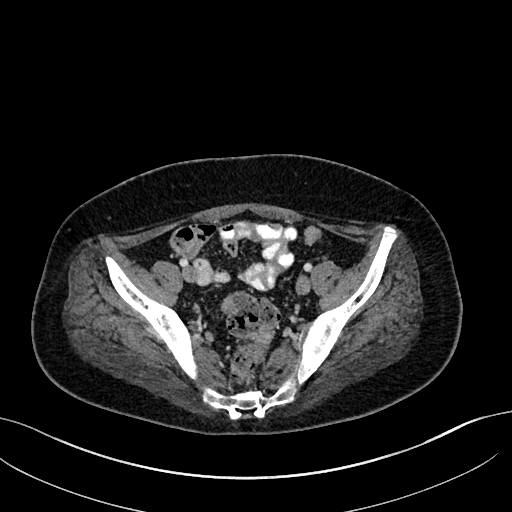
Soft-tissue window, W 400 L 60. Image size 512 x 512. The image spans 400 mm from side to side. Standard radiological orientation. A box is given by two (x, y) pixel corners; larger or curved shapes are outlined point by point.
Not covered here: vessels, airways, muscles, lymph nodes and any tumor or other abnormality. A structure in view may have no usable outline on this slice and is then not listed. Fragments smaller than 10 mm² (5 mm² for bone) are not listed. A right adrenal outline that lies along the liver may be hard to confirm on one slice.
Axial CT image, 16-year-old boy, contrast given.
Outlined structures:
[{"structure": "small intestine", "location": ["outline (241, 220) (260, 224) (275, 222) (284, 227) (295, 226) (296, 238) (287, 243) (294, 257) (292, 264) (276, 277) (272, 288) (265, 291) (256, 289) (237, 276) (254, 262) (265, 262) (261, 254) (261, 244) (242, 237) (237, 241) (237, 255) (233, 257) (222, 245) (217, 230) (196, 256) (208, 260) (215, 270) (220, 266) (224, 268) (230, 279) (223, 283) (213, 281) (203, 286) (198, 284) (195, 267) (170, 246) (172, 232) (185, 224) (212, 223) (221, 226)"]},
{"structure": "large intestine", "location": ["(220, 290)-(282, 347)", "(304, 225)-(321, 245)"]},
{"structure": "rectum", "location": ["(230, 342)-(266, 385)"]},
{"structure": "bones", "location": ["outline (107, 257) (110, 257) (119, 266) (127, 278) (144, 295) (176, 313) (189, 335) (191, 354) (195, 364) (194, 377) (191, 377) (182, 368) (167, 344) (146, 318) (117, 292) (110, 278) (106, 263)", "outline (288, 381) (293, 381) (296, 384) (297, 390) (293, 395) (293, 398) (284, 403) (271, 405) (264, 411) (262, 417) (258, 417) (254, 414) (257, 409) (255, 406) (253, 408) (245, 409) (235, 407) (234, 409) (241, 415) (237, 418) (232, 418) (225, 408) (215, 407) (207, 403) (203, 396) (205, 392) (210, 389) (220, 395) (229, 393) (237, 395) (250, 391) (259, 391) (264, 398) (269, 398)", "outline (386, 227) (395, 231) (395, 238) (390, 246) (376, 288) (348, 318) (322, 362) (306, 379) (300, 382) (298, 371) (301, 368) (303, 346) (310, 328) (321, 314) (341, 305) (356, 292) (367, 275)"]},
{"structure": "skin surface", "location": ["outline (257, 154) (300, 154) (344, 164) (404, 190) (427, 209) (449, 248) (463, 308) (455, 350) (441, 372) (412, 395) (370, 415) (316, 429) (270, 435) (202, 435) (182, 431) (91, 405) (55, 385) (36, 358) (30, 325) (46, 258) (62, 223) (91, 198) (155, 168) (199, 158)"]}]